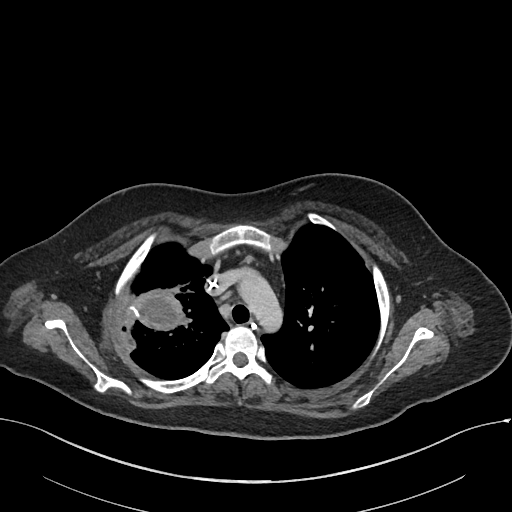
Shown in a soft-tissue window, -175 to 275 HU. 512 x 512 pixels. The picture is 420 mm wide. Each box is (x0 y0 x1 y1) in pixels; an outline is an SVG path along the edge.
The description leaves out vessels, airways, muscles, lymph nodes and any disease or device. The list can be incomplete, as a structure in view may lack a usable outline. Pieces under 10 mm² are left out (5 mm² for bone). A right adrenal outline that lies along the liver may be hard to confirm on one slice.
Axial CT, 15 y, boy, contrast given.
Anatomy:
The spinal canal is at (233 352 247 365). Right lung: outline M170 242L178 244L203 266L211 268L210 273L202 277L203 290L211 297L228 326L219 334L208 359L192 373L176 379H166L147 371L131 355L138 345L132 334L136 323L172 336L177 328H188L193 321L188 315L192 310L189 307L185 310L178 298L181 294L195 293L187 286L188 281L138 293L132 286L150 252Z. The left lung is at outline M308 224L330 228L359 255L373 280L379 310L377 336L367 356L348 375L321 387H299L287 381L269 363L261 339L265 334H275L282 327L286 302L282 255L296 233Z with a hole M311 305L314 312L309 318L307 308Z. The esophagus is at (246 320 261 334). Bones: outline M55 319H60L63 321L72 343L90 364L105 376L122 382L129 389V392L117 386H109L103 391L98 390L95 387L98 381L96 373L92 367L82 359L76 352L66 333L60 327L47 328L45 326V323L48 320Z; outline M151 236L153 237V239L144 258L123 283L119 290L116 292L118 281L124 269L139 248Z; outline M237 327L250 330L255 338L257 348H262L264 360L257 354L254 356V359L270 375L269 383L253 372L240 379L229 371L221 373L211 383L204 379L192 386L174 392H162L143 381L169 382L192 375L210 359L218 344L224 347L226 345L228 333Z with a hole M237 351H242L248 357V363L242 368H238L232 361V357Z; outline M237 226H250L267 234L269 236V248L267 249L254 243L243 242L232 244L213 253L210 246L214 242L215 237Z; (309 214 333 227); outline M420 327H424L430 330L433 333V335L430 338H423L417 340L409 350L404 361L393 370L386 377L383 383L380 384L371 393L368 402L356 409H351V402H356L361 397L370 392L400 361L406 353L416 330Z; outline M374 268H376L379 271L383 278L389 299V312L387 323L379 344L378 343L381 335L382 320L380 306L378 302V295L374 282Z. Skin surface: outline M329 172L369 178L398 192L449 247L472 262L495 285L511 309V350L494 371L438 399L414 405L376 427L325 439L268 440L127 423L83 407L38 381L0 366L1 260L48 238L99 200L119 190L152 182L232 195Z.